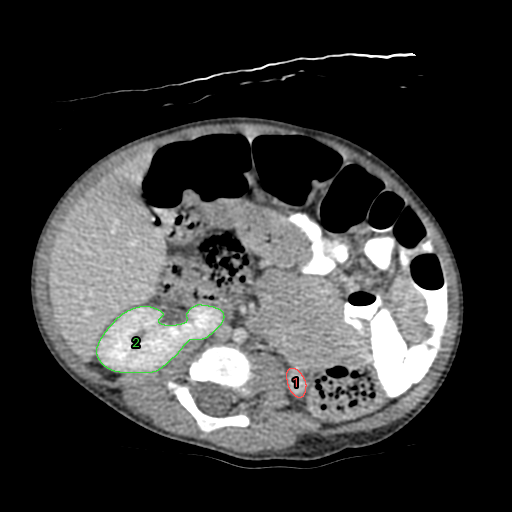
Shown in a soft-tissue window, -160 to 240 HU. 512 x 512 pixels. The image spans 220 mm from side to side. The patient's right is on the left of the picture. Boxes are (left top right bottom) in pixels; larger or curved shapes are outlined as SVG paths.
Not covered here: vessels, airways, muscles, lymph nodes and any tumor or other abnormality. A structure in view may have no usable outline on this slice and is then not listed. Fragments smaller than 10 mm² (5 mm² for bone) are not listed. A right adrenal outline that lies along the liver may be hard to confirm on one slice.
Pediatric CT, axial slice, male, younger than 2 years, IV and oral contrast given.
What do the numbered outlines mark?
1: left kidney
2: right kidney
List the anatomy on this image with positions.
The liver is at outline M145 151L152 154L139 181L137 195L147 219L164 242L157 288L150 299L127 306L103 326L90 360L84 362L69 349L54 314L48 285L52 251L66 217L77 202L106 175Z. The small bowel is at outline M385 188L403 195L421 218L441 258L448 292L445 329L431 364L416 383L392 399L370 361L350 366L336 361L317 367L306 378L298 367L290 365L269 343L251 332L246 322L256 315L260 300L248 290L264 273L257 266L262 258L249 249L236 229L212 227L192 206L182 204L186 191H191L203 204L217 200L251 199L304 212L317 220L331 236H342L365 222L373 201Z. The large bowel is at outline M232 132L250 139L260 133L308 135L327 144L347 161L361 164L382 178L385 186L373 198L363 222L338 235L327 232L318 219L301 209L260 202L252 197L203 202L192 190L185 189L182 207L192 209L212 229L233 230L258 258L255 263L261 273L243 292L232 311L234 318L227 321L226 312L217 305L194 302L187 307L156 297L167 241L146 214L138 190L150 160L161 144L202 134Z; outline M334 364L345 367L372 365L383 388L385 404L367 415L342 423L331 422L311 413L306 408L307 387L310 379L316 371Z. Right kidney: outline M197 304L220 309L224 316L221 324L205 338L190 339L158 370L119 372L107 368L98 359L96 347L100 338L114 320L127 310L150 306L163 313L158 320L160 323L175 325L185 322L188 310Z. The left kidney is at (286 368 306 397). Bone: outline M170 382L178 387L187 388L197 409L201 413L213 418H226L244 415L248 419V424L245 426L225 425L211 429L209 431L202 429L198 424L197 420L178 399L175 393L176 389L168 385Z; (190 347 249 387). The body surface (skin) is at outline M230 118L269 120L316 130L367 151L390 168L417 197L449 247L461 289V326L453 357L442 381L424 406L405 424L378 441L358 447L348 446L314 459H245L168 437L137 423L88 390L59 363L46 342L38 306V256L50 215L69 188L97 162L131 142L187 124Z.